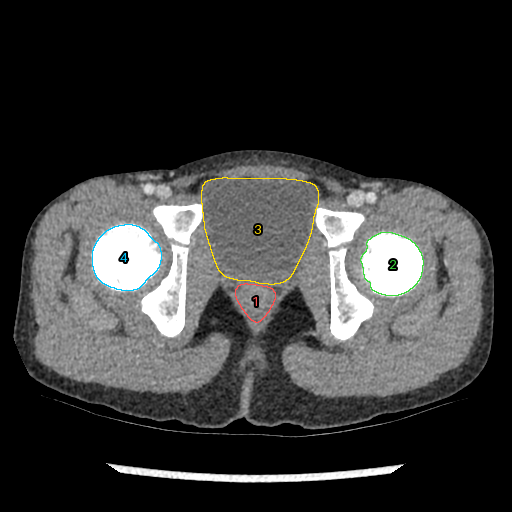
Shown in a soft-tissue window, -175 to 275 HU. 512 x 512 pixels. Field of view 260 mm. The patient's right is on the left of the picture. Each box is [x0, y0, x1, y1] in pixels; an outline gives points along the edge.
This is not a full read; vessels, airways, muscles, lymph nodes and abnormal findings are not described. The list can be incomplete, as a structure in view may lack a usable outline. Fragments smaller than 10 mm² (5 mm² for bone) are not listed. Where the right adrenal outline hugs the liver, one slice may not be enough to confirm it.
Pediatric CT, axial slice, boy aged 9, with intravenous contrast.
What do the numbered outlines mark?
1: rectum
2: left proximal femur
3: urinary bladder
4: right proximal femur
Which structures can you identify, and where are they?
| Label | Position |
|---|---|
| Right proximal femur | outline 124,224 132,224 144,229 158,243 161,251 161,260 157,270 139,288 133,290 116,289 102,283 96,277 92,266 92,250 98,238 106,230 |
| Urinary bladder | outline 222,177 286,178 316,186 318,204 311,233 293,273 285,281 268,284 237,280 224,276 218,270 204,229 201,190 205,181 |
| Rectum | [235, 283, 275, 322] |
| Left proximal femur | outline 380,232 392,232 404,236 414,242 421,252 423,259 421,276 417,283 404,293 398,295 378,293 371,289 370,283 364,278 360,258 366,250 367,240 |
| Other bones | outline 172,244 186,247 188,252 184,326 178,334 169,337 161,333 150,317 142,311 141,300 145,295 153,291 169,273 173,257; [153, 203, 202, 244]; [315, 207, 364, 247]; outline 341,248 345,248 346,250 344,268 347,278 358,292 373,305 371,316 362,321 354,334 345,340 336,338 329,328 331,318 329,253 |
| Outer skin contour | outline 238,150 289,152 369,176 417,182 443,193 466,209 487,237 494,277 491,344 487,359 476,377 458,392 434,403 328,429 261,427 247,423 198,428 152,421 73,399 38,381 22,358 14,327 24,245 30,227 42,209 66,190 91,178 171,168 |